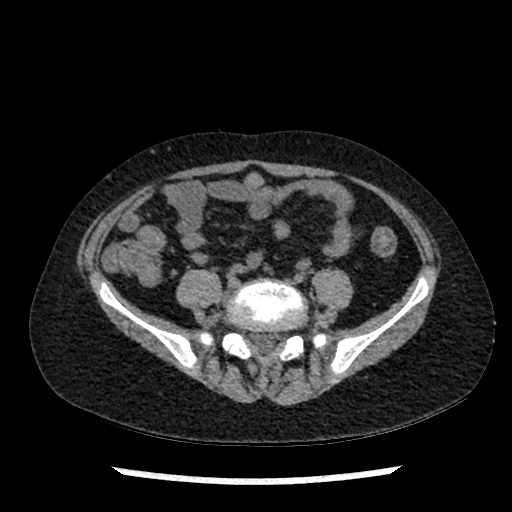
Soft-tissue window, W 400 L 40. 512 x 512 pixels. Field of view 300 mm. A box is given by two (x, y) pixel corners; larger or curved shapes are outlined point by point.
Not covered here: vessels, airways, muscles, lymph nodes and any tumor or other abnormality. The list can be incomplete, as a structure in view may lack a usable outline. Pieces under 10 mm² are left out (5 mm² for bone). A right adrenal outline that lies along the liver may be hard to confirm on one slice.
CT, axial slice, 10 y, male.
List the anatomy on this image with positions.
| Structure | Location |
|---|---|
| Large intestine | (101, 239)-(162, 287); (370, 225)-(397, 257); about 9.8 cm² on this slice |
| Small intestine | outline (152, 188) (153, 193) (134, 212) (139, 216) (139, 225) (141, 227) (146, 224) (150, 224) (156, 226) (163, 232) (166, 237) (166, 242) (162, 250) (159, 250) (151, 244) (136, 237) (134, 231) (127, 232) (117, 226) (118, 219) (126, 208) (137, 198); outline (305, 178) (336, 181) (350, 192) (355, 204) (347, 214) (348, 223) (351, 227) (360, 224) (366, 231) (345, 255) (328, 255) (322, 249) (323, 244) (333, 238) (329, 228) (334, 221) (336, 206) (321, 194) (310, 196) (301, 190) (293, 191) (280, 205) (273, 206) (268, 216) (257, 220) (251, 217) (246, 200) (227, 200) (206, 194) (202, 207) (203, 221) (197, 228) (206, 241) (193, 249) (186, 249) (173, 228) (179, 219) (178, 212) (167, 203) (159, 190) (164, 184) (191, 179) (204, 184) (230, 179) (254, 189); (190, 251)-(208, 266); outline (258, 248) (261, 248) (263, 250) (263, 259) (255, 268) (246, 272) (235, 272) (231, 270) (232, 265) (235, 263) (244, 265) (247, 262) (246, 255); (271, 217)-(290, 239); (294, 258)-(311, 269); about 29.7 cm² on this slice |
| Urinary bladder | (244, 172)-(264, 187) |
| Skeleton | outline (103, 283) (107, 286) (117, 301) (136, 317) (159, 330) (177, 334) (186, 339) (195, 357) (195, 361) (191, 366) (189, 367) (184, 365) (151, 331) (137, 323) (112, 305) (106, 303) (100, 295) (100, 290); (201, 334)-(211, 343); (222, 333)-(250, 357); (236, 282)-(301, 322); (280, 336)-(303, 359); (314, 335)-(325, 346); outline (420, 278) (423, 278) (427, 284) (426, 295) (365, 346) (343, 371) (336, 372) (332, 368) (331, 364) (336, 356) (338, 343) (346, 338) (368, 334) (387, 323) (408, 302) |
| Outer skin contour | outline (284, 130) (332, 134) (371, 148) (417, 180) (452, 219) (485, 282) (495, 321) (491, 353) (470, 392) (442, 412) (377, 435) (250, 446) (191, 443) (139, 433) (107, 422) (58, 396) (43, 377) (32, 351) (30, 309) (54, 243) (67, 218) (86, 193) (128, 158) (171, 138) (210, 131) (253, 134) |